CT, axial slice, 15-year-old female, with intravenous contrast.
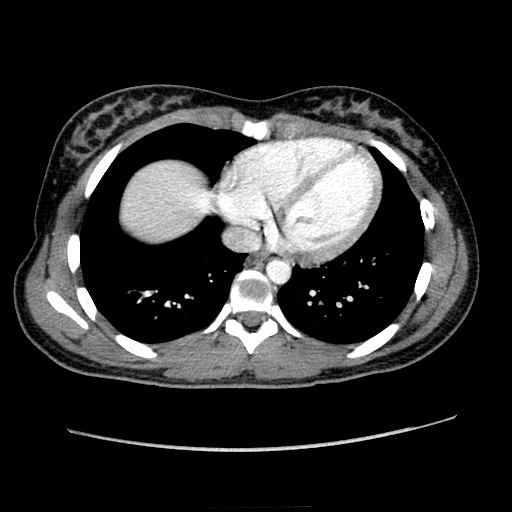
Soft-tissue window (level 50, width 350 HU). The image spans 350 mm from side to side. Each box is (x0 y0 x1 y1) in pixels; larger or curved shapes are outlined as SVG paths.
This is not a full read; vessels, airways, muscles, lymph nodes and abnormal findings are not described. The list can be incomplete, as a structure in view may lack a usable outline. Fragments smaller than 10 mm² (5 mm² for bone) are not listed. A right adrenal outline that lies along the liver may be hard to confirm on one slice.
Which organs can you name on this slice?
Spinal canal, right lung, left lung, heart, esophagus, right breast, left breast and liver.
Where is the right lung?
Outline M177 124L228 130L253 142L226 159L215 178L201 165L184 157H158L140 165L121 188L115 211L117 229L130 245L154 247L175 242L208 220L213 225L217 241L226 250L243 255V260L241 268L229 282L221 308L208 323L177 336L143 341L121 331L94 302L84 279L80 236L90 199L112 163L139 140Z with a hole M132 287L160 291L135 306L138 295L133 292L128 296L125 294Z with a hole M186 292L196 297L195 305L183 298Z with a hole M167 299L180 301L182 308H163L161 305Z with a hole M152 313L158 315L155 321L146 318Z.
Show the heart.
Outline M299 138H331L355 144L372 157L380 174L377 206L364 230L343 251L316 263H301L282 257L240 237L225 223L218 206L224 172L239 154L260 144Z.
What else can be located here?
- Spinal canal: (243 311 260 326)
- Left lung: outline M374 150L395 167L419 207L423 225L421 264L404 305L382 329L358 341H329L297 327L284 314L278 293L290 281L296 267L324 272L329 269L330 262L345 254L366 233L384 194V176L373 155Z with a hole M373 255L377 256V263L371 266L369 261Z with a hole M359 279L370 285L367 292L357 288L355 283Z with a hole M311 287L321 291L308 307L305 301Z with a hole M348 293L354 297L350 304L341 299Z with a hole M336 299L344 304L342 308L335 306Z
- Esophagus: (246 251 268 264)
- Right breast: outline M152 91L187 94L192 100L132 121L73 171L67 175H60L57 172L58 158L64 142L83 118L119 98L139 97Z
- Left breast: outline M332 94L353 99L371 97L377 108L386 114L399 117L423 139L436 154L439 161L438 166L436 168L428 167L395 138L386 133L329 121L316 115L296 111L293 107L294 103L301 98Z
- Liver: outline M162 160L185 162L196 168L212 192V208L187 232L166 241L146 243L121 226L119 207L133 176L148 164Z
- Bones: outline M50 291L55 292L87 324V327L83 328L68 315L58 311L49 302L47 298V294Z; (67 235 79 271); outline M79 288H84L87 291L95 306L96 312L93 319L85 312L79 302L77 297V290Z; outline M118 145L119 148L114 158L92 191L87 196L85 194L86 186L94 168L110 150Z; outline M119 335L125 336L136 342L143 344L148 347L155 355L151 358H147L133 354L124 348L117 341L116 337Z; outline M234 286L238 287L239 294L242 297L247 298L249 300L251 299L256 302H263L266 297L270 294V305L277 306L279 308L285 320L299 335H293L288 332L270 313L264 310H239L235 312L230 311L214 330L206 332L205 330L215 321L224 306L231 302V292Z; outline M229 319L235 320L239 323L242 329L247 333H256L261 328L264 322L270 319L276 323L277 331L274 334L263 339L254 348L253 351L249 353L242 341L237 336L232 335L225 330V323Z; (238 270 267 281); (243 122 266 138); outline M393 324L397 326V329L392 336L379 347L362 356H348V354L351 353L357 347Z; outline M373 140L381 142L391 148L403 161L405 170L400 169L384 155L372 143Z; outline M425 263H428L432 267V271L430 274L428 284L424 292L418 299L415 291V284L420 269Z; (420 200 434 228)
- Skin surface: outline M147 84L192 86L250 100L273 98L317 86H350L374 92L399 106L429 133L441 149L473 222L479 275L473 302L458 328L431 353L399 369L289 389L162 387L84 375L50 359L24 333L14 306L13 286L18 267L34 239L36 204L52 148L63 126L84 105L115 90Z